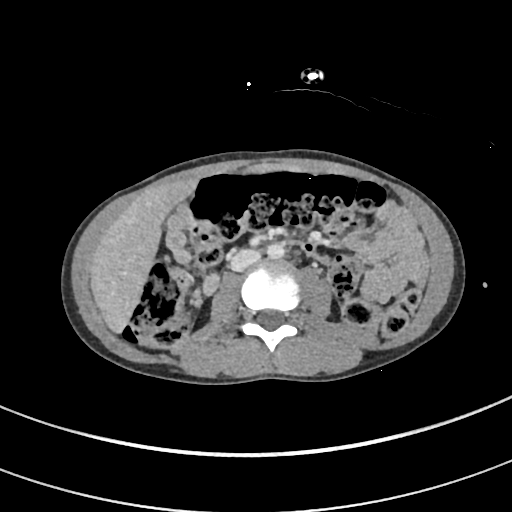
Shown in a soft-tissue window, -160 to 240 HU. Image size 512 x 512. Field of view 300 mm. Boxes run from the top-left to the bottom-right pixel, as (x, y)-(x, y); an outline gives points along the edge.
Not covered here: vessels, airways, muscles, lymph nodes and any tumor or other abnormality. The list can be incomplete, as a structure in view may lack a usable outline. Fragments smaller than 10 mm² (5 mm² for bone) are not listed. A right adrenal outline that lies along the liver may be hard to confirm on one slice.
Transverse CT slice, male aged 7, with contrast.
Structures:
| Structure | Location |
|---|---|
| Liver | outline (188, 179) (195, 179) (196, 183) (163, 216) (149, 269) (124, 326) (115, 332) (106, 322) (92, 288) (91, 269) (98, 244) (115, 220) (140, 195) (164, 184); outline (264, 163) (291, 164) (328, 171) (308, 171) (291, 169) (275, 169) (259, 172) (246, 171) (246, 168) (251, 165) |
| Large intestine | outline (158, 256) (184, 277) (187, 283) (185, 301) (192, 314) (191, 326) (185, 337) (177, 344) (163, 348) (141, 346) (127, 341) (122, 336); outline (274, 171) (359, 177) (385, 186) (392, 196) (372, 212) (341, 209) (328, 223) (316, 223) (309, 229) (282, 225) (261, 231) (247, 230) (222, 245) (223, 259) (219, 263) (200, 267) (190, 240) (193, 219) (189, 208) (199, 180) (215, 173); outline (289, 239) (312, 243) (320, 256) (326, 254) (333, 257) (338, 253) (354, 256) (359, 261) (361, 270) (357, 285) (351, 294) (352, 297) (365, 297) (387, 306) (394, 303) (402, 293) (424, 280) (419, 302) (408, 323) (396, 334) (384, 337) (379, 327) (373, 330) (346, 321) (342, 315) (344, 300) (333, 293) (327, 278) (326, 266) (299, 245) (289, 243) (287, 241) |
| Small intestine | outline (182, 202) (187, 205) (192, 221) (191, 226) (183, 231) (186, 236) (184, 247) (190, 254) (189, 269) (175, 260) (172, 250) (166, 244) (167, 231) (163, 224) (171, 210) (176, 205); (202, 272)-(219, 296); outline (393, 200) (414, 219) (428, 255) (429, 267) (426, 277) (416, 282) (409, 280) (401, 291) (381, 303) (360, 291) (364, 274) (374, 265) (358, 252) (327, 236) (323, 227) (330, 224) (340, 212) (351, 211) (357, 218) (365, 219) (367, 228) (373, 224) (375, 213) |
| Bones | (241, 268)-(298, 310); outline (247, 323) (257, 324) (268, 332) (272, 332) (282, 325) (293, 326) (297, 331) (292, 336) (283, 337) (271, 351) (261, 337) (258, 335) (246, 334) (244, 332) (242, 326) |
| Skin surface | outline (286, 149) (331, 152) (367, 164) (416, 188) (444, 213) (461, 244) (465, 280) (455, 312) (436, 335) (390, 363) (342, 379) (263, 379) (225, 385) (185, 383) (137, 373) (102, 357) (80, 338) (64, 309) (61, 270) (68, 244) (90, 212) (116, 192) (187, 160) (224, 152) |